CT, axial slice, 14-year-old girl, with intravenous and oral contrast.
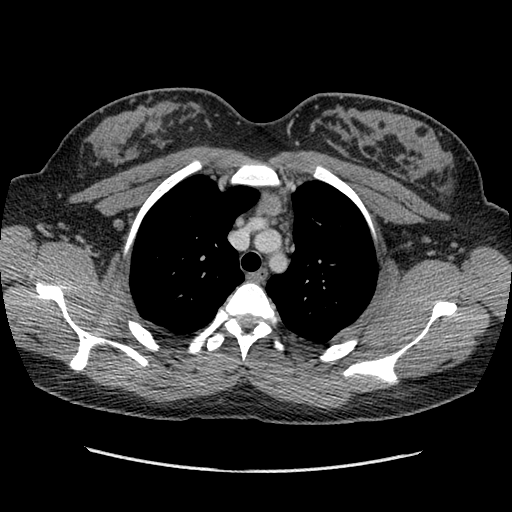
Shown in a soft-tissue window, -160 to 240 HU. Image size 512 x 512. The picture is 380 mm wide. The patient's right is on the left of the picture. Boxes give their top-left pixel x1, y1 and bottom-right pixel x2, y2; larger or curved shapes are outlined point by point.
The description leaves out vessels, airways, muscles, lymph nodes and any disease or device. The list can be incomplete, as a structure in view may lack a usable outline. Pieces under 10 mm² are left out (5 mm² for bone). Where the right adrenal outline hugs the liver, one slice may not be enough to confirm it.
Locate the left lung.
Outline [315, 181, 331, 186, 355, 205, 367, 226, 377, 264, 375, 287, 368, 303, 353, 321, 322, 342, 289, 329, 274, 302, 274, 277, 288, 269, 296, 249, 292, 233, 292, 195, 302, 185].
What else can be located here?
- Spinal canal: x1=239 y1=314 x2=256 y2=328
- Right lung: outline [193, 176, 208, 178, 224, 195, 238, 186, 250, 188, 255, 192, 255, 202, 233, 220, 225, 237, 229, 243, 227, 264, 242, 281, 225, 298, 210, 321, 193, 331, 177, 333, 140, 314, 130, 288, 130, 271, 134, 245, 144, 217, 165, 194]
- Thymus: x1=256 y1=191 x2=283 y2=218
- Esophagus: outline [264, 264, 266, 264, 267, 273, 267, 276, 265, 278, 259, 281, 247, 281, 245, 279, 246, 274, 258, 270]
- Right breast: outline [176, 91, 202, 91, 217, 98, 239, 119, 237, 137, 222, 143, 181, 147, 78, 185, 60, 187, 48, 183, 47, 172, 53, 156, 63, 141, 85, 121, 135, 96]
- Left breast: outline [324, 95, 362, 96, 402, 105, 448, 130, 465, 147, 475, 165, 479, 177, 479, 201, 463, 211, 445, 211, 386, 173, 321, 151, 285, 146, 278, 136, 282, 123, 307, 102]
- Skeleton: outline [38, 283, 42, 285, 55, 285, 58, 287, 62, 286, 60, 289, 64, 299, 66, 311, 70, 319, 80, 329, 87, 332, 90, 335, 102, 338, 104, 340, 95, 343, 90, 347, 88, 350, 86, 363, 81, 369, 75, 369, 70, 365, 71, 361, 78, 352, 78, 348, 80, 345, 79, 336, 66, 320, 61, 308, 55, 300, 51, 298, 44, 299, 37, 297, 39, 295, 36, 290, 36, 285]; outline [110, 342, 121, 344, 131, 348, 144, 358, 147, 361, 147, 363, 145, 365, 142, 365, 134, 358, 128, 355, 125, 351, 111, 344]; outline [196, 161, 199, 162, 200, 167, 183, 177, 165, 191, 144, 213, 126, 249, 125, 246, 134, 221, 146, 200, 155, 189, 166, 179]; outline [130, 322, 135, 322, 145, 329, 151, 336, 157, 348, 153, 350, 141, 343, 132, 333, 129, 327]; outline [221, 310, 227, 314, 227, 318, 223, 320, 210, 334, 200, 341, 201, 345, 198, 351, 192, 352, 190, 349, 191, 345, 194, 344, 202, 333, 214, 322]; x1=207 y1=335 x2=223 y2=350; x1=225 y1=284 x2=273 y2=318; outline [232, 318, 237, 322, 241, 330, 240, 334, 242, 336, 252, 336, 254, 329, 261, 321, 267, 324, 270, 328, 269, 333, 262, 337, 259, 337, 249, 346, 245, 357, 243, 358, 240, 345, 238, 343, 238, 339, 226, 328, 225, 325, 226, 322]; x1=232 y1=165 x2=278 y2=185; x1=276 y1=342 x2=281 y2=349; outline [317, 167, 327, 170, 346, 184, 356, 194, 369, 215, 371, 225, 360, 208, 351, 198, 332, 184, 314, 175]; outline [352, 340, 355, 342, 355, 344, 353, 348, 345, 355, 329, 361, 324, 361, 321, 358, 321, 356, 333, 345, 342, 344]; outline [439, 301, 445, 301, 455, 304, 455, 311, 451, 315, 438, 316, 429, 325, 424, 335, 399, 355, 392, 368, 393, 373, 396, 377, 394, 381, 386, 381, 381, 378, 377, 378, 379, 377, 376, 375, 363, 373, 355, 373, 348, 376, 344, 375, 344, 372, 352, 365, 390, 356, 411, 343, 427, 326, 432, 315, 433, 308]
- Outer skin contour: outline [182, 87, 212, 92, 255, 122, 279, 118, 319, 93, 348, 92, 376, 96, 431, 116, 464, 143, 477, 163, 485, 194, 510, 219, 511, 240, 509, 298, 491, 354, 469, 392, 442, 405, 402, 417, 295, 425, 256, 419, 135, 417, 72, 403, 44, 391, 35, 383, 14, 339, 1, 294, 1, 218, 10, 187, 18, 177, 40, 169, 66, 134, 98, 108, 137, 92]